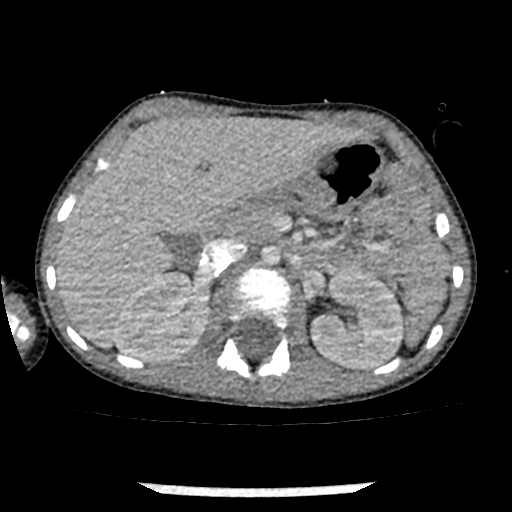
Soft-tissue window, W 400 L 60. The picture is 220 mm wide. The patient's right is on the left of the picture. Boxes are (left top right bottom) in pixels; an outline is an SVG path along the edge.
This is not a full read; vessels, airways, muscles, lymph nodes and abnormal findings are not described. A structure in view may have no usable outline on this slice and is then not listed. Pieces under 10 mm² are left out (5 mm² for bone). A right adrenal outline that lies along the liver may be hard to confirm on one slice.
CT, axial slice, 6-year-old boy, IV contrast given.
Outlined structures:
Liver: outline M178 117L311 121L361 130L378 137L339 141L321 148L298 175L250 191L212 209L199 230L175 227L158 230L156 239L171 267L129 295L117 314L113 342L108 348H103L73 326L64 308L57 278L60 240L83 193L110 168L135 130L154 120Z
Right kidney: outline M173 272L185 274L189 279L190 298L209 307L201 334L186 351L167 361L151 363L124 354L115 341L116 324L123 307L146 284Z
Gallbladder: outline M172 229L192 232L200 240L202 248L201 255L198 262L192 267H179L169 257L160 243L158 239V234L163 230Z
Duodenum: outline M284 183L287 184L288 208L270 205L260 207L253 213V221L260 227L275 229L300 244H312L321 248L324 251V258L322 265L318 267L309 266L300 256L279 245L244 241L213 233L205 227L207 217L217 209L249 194Z
Vertebral canal: outline M252 317L263 318L271 322L277 330L278 338L276 344L271 350L265 353H246L237 346L234 340V329L236 325L242 320Z
Pancreas: (254 207 285 227)
Stomach: outline M356 140L371 141L382 153L381 170L372 190L351 211L335 221H319L295 212L290 206L288 189L306 178L315 155L330 146Z
Left kidney: outline M342 270L360 271L379 279L391 290L399 304L403 319L401 342L394 354L380 365L365 369L340 365L323 355L312 340L311 323L325 314L339 318L348 331L358 328L356 310L335 301L328 290L331 277Z
Small bowel: outline M387 193L407 200L410 218L425 226L447 250L450 270L444 278L448 284L445 301H431L409 309L404 302V292L396 283L362 269L338 268L326 262V255L331 249L354 253L361 249L387 252L392 248L394 240L388 232L364 225L359 216L360 208L368 200Z
Large bowel: outline M392 162L403 165L423 188L431 204V218L429 223L425 224L416 221L412 217L411 202L404 196L392 191L382 182V172L385 166Z; outline M432 303H440L442 304V306L419 342L415 346L408 348L404 340L406 316L413 310Z
Bone: (9 315 16 327); (18 328 26 336); (46 268 55 286); (58 197 74 220); (68 329 85 347); (98 161 106 168); (119 356 140 367); outline M229 341H231L234 344L239 356L247 366L248 374L246 376L241 375L232 369L224 368L220 366L218 363V360L226 344Z; outline M251 269L271 270L286 282L289 289L288 299L280 313L284 320V325L281 326L278 324V316L276 314L251 307L248 300L242 294L240 290V280Z; outline M283 341L287 345L289 358L288 368L279 375H262L259 372L261 367L271 359L275 350Z; (377 361 397 373); (428 327 441 346); (436 215 449 235); (453 267 463 285)
Body surface (skin): outline M173 90L270 105L301 102L364 104L395 117L429 149L463 213L477 265L475 293L467 318L449 350L430 371L405 387L363 401L306 409H267L146 393L99 377L60 349H50L34 357L21 351L1 307L4 303L1 284L23 280L31 273L42 221L58 187L106 125L138 99Z